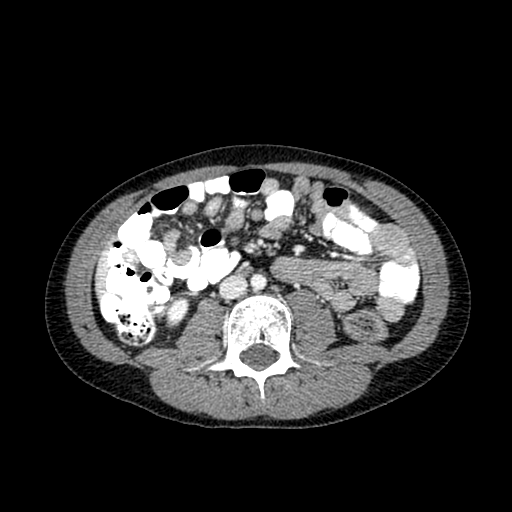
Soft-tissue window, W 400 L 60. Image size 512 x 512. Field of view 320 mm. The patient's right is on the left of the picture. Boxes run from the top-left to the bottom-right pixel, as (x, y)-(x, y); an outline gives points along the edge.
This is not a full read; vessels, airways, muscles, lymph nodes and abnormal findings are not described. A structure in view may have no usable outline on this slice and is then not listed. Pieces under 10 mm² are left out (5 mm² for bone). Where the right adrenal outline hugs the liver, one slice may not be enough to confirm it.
Axial CT, 11-year-old boy, with intravenous and oral contrast.
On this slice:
Liver at outline (108, 239) (111, 239) (112, 243) (108, 253) (103, 295) (99, 301) (96, 292) (96, 272) (102, 248); 2.1 cm². Large intestine: outline (115, 241) (131, 249) (145, 268) (165, 268) (172, 276) (165, 310) (151, 340) (141, 346) (121, 341) (115, 327) (106, 321) (100, 309) (105, 293) (109, 254); (341, 309)-(387, 343); 24.6 cm². The small intestine is at outline (245, 168) (265, 169) (268, 175) (278, 180) (280, 188) (290, 191) (291, 181) (299, 175) (340, 186) (349, 191) (354, 205) (380, 224) (395, 222) (400, 225) (411, 240) (421, 269) (415, 302) (406, 306) (397, 322) (392, 322) (378, 311) (372, 295) (359, 295) (354, 299) (356, 305) (352, 309) (336, 312) (321, 294) (305, 283) (276, 281) (270, 266) (277, 258) (354, 262) (375, 271) (382, 264) (376, 254) (360, 255) (338, 243) (312, 235) (308, 225) (313, 213) (306, 195) (293, 203) (293, 228) (280, 241) (260, 237) (256, 233) (260, 224) (250, 219) (242, 228) (229, 233) (227, 244) (237, 250) (240, 259) (228, 274) (202, 290) (191, 290) (167, 267) (145, 266) (138, 254) (118, 237) (119, 226) (159, 190); 93.6 cm². Right kidney at (166, 297)-(187, 327); 1.9 cm². Bones at outline (259, 295) (275, 298) (284, 303) (288, 309) (290, 313) (288, 348) (291, 359) (298, 365) (298, 367) (290, 366) (282, 374) (269, 375) (263, 383) (263, 397) (254, 378) (237, 376) (230, 368) (221, 370) (209, 368) (226, 358) (228, 347) (226, 330) (228, 318) (234, 307) (247, 298) with a hole (255, 342) (268, 343) (280, 353) (276, 362) (261, 371) (252, 369) (239, 359) (239, 353). The skin surface is at outline (239, 144) (294, 146) (367, 164) (407, 186) (439, 216) (461, 254) (469, 281) (471, 304) (467, 327) (457, 350) (429, 380) (390, 403) (330, 425) (304, 429) (235, 429) (190, 425) (158, 416) (94, 388) (63, 362) (48, 334) (44, 297) (54, 258) (78, 219) (110, 190) (137, 174) (190, 154).